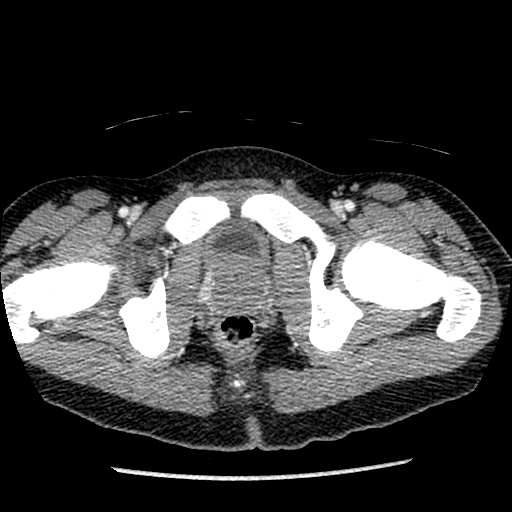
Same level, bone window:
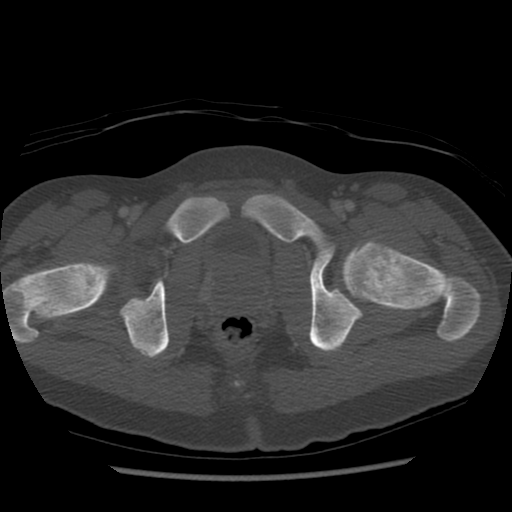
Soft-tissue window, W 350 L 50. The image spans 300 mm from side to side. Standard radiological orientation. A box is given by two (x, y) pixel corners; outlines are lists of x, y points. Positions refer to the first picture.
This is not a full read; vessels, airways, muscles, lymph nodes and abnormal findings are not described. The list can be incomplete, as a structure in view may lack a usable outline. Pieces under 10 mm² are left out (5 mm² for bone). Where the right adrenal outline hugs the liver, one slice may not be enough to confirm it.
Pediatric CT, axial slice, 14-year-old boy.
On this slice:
| Organ or tissue | Where |
|---|---|
| Urinary bladder | (202, 220)-(269, 264) |
| Rectum | (214, 314)-(260, 355) |
| Prostate | outline (216, 268) (243, 268) (261, 272) (271, 284) (271, 297) (267, 305) (261, 310) (253, 312) (211, 309) (202, 297) (202, 282) |
| Right proximal femur | outline (80, 262) (107, 264) (112, 269) (116, 282) (94, 303) (77, 311) (54, 317) (35, 313) (32, 323) (38, 331) (37, 338) (33, 341) (17, 342) (12, 333) (3, 290) (23, 276) |
| Left proximal femur | outline (367, 242) (377, 242) (447, 275) (468, 281) (481, 300) (480, 313) (472, 328) (456, 341) (444, 341) (435, 332) (443, 317) (444, 302) (441, 299) (423, 309) (400, 309) (353, 295) (344, 281) (344, 263) (352, 249) |
| Other bones | outline (158, 279) (162, 281) (165, 288) (165, 309) (169, 342) (166, 349) (151, 358) (141, 354) (131, 344) (124, 320) (119, 311) (133, 297) (146, 298) (151, 293) (154, 283); (166, 196)-(229, 244); outline (256, 194) (280, 196) (313, 220) (325, 240) (334, 246) (333, 255) (323, 271) (323, 284) (329, 290) (338, 288) (362, 313) (354, 322) (346, 340) (335, 351) (320, 352) (323, 351) (314, 346) (307, 334) (311, 321) (308, 280) (312, 267) (308, 262) (312, 263) (319, 251) (315, 242) (305, 235) (285, 242) (256, 219) (242, 215) (243, 204) |
| Skin surface | outline (226, 146) (279, 150) (340, 174) (398, 172) (421, 176) (444, 186) (460, 198) (510, 251) (511, 256) (510, 298) (493, 350) (474, 387) (458, 399) (386, 427) (294, 450) (236, 453) (186, 449) (107, 429) (49, 402) (24, 364) (1, 301) (1, 215) (24, 192) (49, 180) (84, 175) (139, 178) (196, 152) |